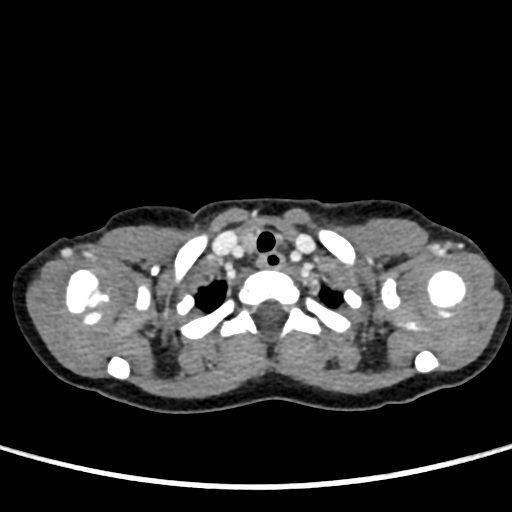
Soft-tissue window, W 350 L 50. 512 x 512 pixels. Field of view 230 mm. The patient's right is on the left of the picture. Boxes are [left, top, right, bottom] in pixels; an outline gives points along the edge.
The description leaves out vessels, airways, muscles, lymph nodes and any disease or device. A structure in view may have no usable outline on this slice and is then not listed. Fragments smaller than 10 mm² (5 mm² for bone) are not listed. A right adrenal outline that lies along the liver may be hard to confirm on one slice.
Pediatric CT, axial slice, 2-year-old male, with contrast.
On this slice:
Vertebral canal: [256, 304, 282, 332]
Right lung: [197, 282, 225, 310]
Left lung: [321, 289, 339, 305]
Esophagus: [256, 252, 285, 269]
Bone: [66, 270, 107, 312]; [85, 313, 100, 323]; [108, 357, 129, 378]; [136, 286, 149, 309]; outline 201,236 204,236 206,238 204,248 185,273 179,279 177,279 175,260 178,252 190,240; [177, 295, 193, 314]; outline 229,300 233,303 232,310 201,337 189,338 183,334 181,330 183,326 195,319 212,313; [221, 311, 255, 335]; [239, 271, 298, 304]; outline 293,308 297,308 306,316 313,318 319,326 319,332 310,333 292,328 283,334 284,326; outline 308,299 313,300 324,308 339,314 349,322 349,325 343,331 337,331 329,327 315,313 308,309 306,303; outline 323,230 334,232 341,236 350,244 354,251 354,258 351,263 342,261 323,244 319,235 320,232; [344, 289, 361, 308]; [382, 278, 399, 308]; [415, 351, 437, 371]; [428, 271, 464, 307]
Body surface (skin): outline 242,198 386,199 416,209 470,239 510,278 510,336 485,368 457,386 398,405 351,412 266,401 202,414 160,413 67,383 36,356 18,326 12,306 14,277 30,257 56,240 92,230 131,208 150,205 196,207